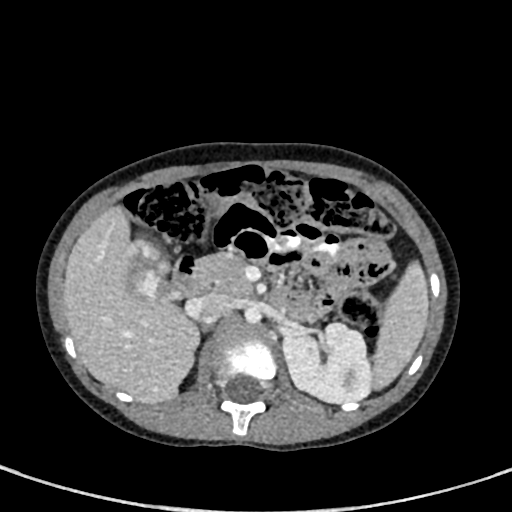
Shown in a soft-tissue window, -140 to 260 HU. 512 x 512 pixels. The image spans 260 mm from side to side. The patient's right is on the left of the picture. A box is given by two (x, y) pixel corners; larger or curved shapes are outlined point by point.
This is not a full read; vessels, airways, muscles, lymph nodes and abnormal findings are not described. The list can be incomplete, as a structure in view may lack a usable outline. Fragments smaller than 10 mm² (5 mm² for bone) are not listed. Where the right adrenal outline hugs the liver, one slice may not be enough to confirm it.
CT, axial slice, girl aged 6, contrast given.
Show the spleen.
Outline (413, 260) (419, 264) (427, 287) (425, 328) (400, 372) (383, 387) (375, 390) (372, 386) (372, 368) (386, 306).
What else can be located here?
Vertebral canal: outline (240, 373) (253, 376) (260, 382) (265, 390) (260, 399) (252, 403) (241, 404) (236, 403) (229, 398) (226, 392) (226, 384) (233, 375)
Liver: outline (115, 206) (123, 211) (128, 228) (129, 239) (123, 254) (127, 257) (139, 255) (155, 263) (133, 276) (135, 289) (149, 299) (167, 299) (195, 324) (199, 333) (200, 340) (193, 352) (195, 362) (177, 385) (177, 395) (171, 399) (144, 402) (104, 384) (82, 362) (70, 333) (64, 303) (64, 279) (72, 249) (88, 225)
Gallbladder: outline (137, 232) (147, 232) (157, 235) (168, 250) (171, 256) (171, 260) (168, 259) (162, 253) (157, 245) (152, 241) (139, 237) (135, 238)
Pancreas: outline (217, 253) (232, 256) (246, 264) (244, 273) (253, 287) (253, 292) (249, 296) (237, 296) (213, 292) (206, 289) (200, 283) (196, 275) (196, 264) (198, 260) (205, 256)
Duodenum: outline (185, 251) (191, 252) (196, 257) (194, 265) (195, 277) (199, 284) (207, 291) (202, 295) (194, 297) (186, 296) (176, 285) (171, 277) (172, 268) (176, 260)
Small bowel: outline (228, 199) (248, 201) (279, 230) (304, 222) (329, 232) (382, 239) (390, 247) (395, 267) (377, 283) (344, 293) (335, 308) (322, 318) (313, 323) (302, 323) (275, 309) (269, 293) (273, 286) (314, 288) (317, 283) (310, 273) (298, 267) (267, 272) (243, 258) (232, 247) (219, 249) (213, 246) (213, 212) (218, 204)
Large bowel: outline (247, 163) (266, 164) (354, 184) (395, 221) (397, 230) (391, 238) (385, 239) (331, 231) (306, 221) (280, 229) (247, 199) (230, 197) (213, 208) (202, 244) (169, 244) (159, 233) (136, 225) (119, 202) (131, 189) (162, 178) (195, 176); outline (354, 290) (363, 290) (368, 292) (382, 305) (383, 313) (381, 325) (377, 338) (374, 341) (371, 341) (358, 328) (342, 319) (338, 314) (338, 306) (341, 298) (348, 292)
Right kidney: outline (137, 239) (144, 240) (153, 244) (165, 257) (170, 265) (168, 270) (159, 278) (156, 294) (154, 297) (148, 297) (141, 293) (134, 283) (134, 278) (138, 274) (153, 268) (156, 265) (156, 262) (138, 253) (127, 255) (124, 252) (126, 247)
Left kidney: outline (336, 322) (358, 331) (365, 343) (371, 388) (359, 401) (331, 403) (302, 391) (294, 383) (286, 365) (282, 350) (284, 338) (305, 334) (315, 338) (323, 363) (328, 356) (325, 328)
Bone: (66, 338)-(75, 357); (117, 392)-(131, 401); outline (227, 400) (244, 405) (260, 401) (264, 404) (265, 408) (262, 412) (256, 412) (251, 416) (247, 423) (245, 434) (240, 435) (233, 431) (232, 414) (222, 409) (221, 407) (222, 403); outline (248, 342) (258, 342) (265, 346) (269, 351) (275, 366) (275, 372) (271, 378) (261, 379) (243, 371) (236, 371) (233, 373) (230, 372) (232, 367) (228, 358) (231, 355) (228, 352) (240, 347) (243, 348) (244, 345); (342, 403)-(358, 410); (409, 356)-(421, 374); (430, 274)-(439, 296)
Body surface (skin): outline (209, 142) (300, 142) (355, 152) (377, 162) (402, 180) (439, 224) (453, 252) (459, 276) (456, 326) (447, 355) (427, 390) (390, 424) (347, 443) (298, 451) (239, 445) (164, 445) (132, 435) (101, 417) (73, 391) (56, 367) (42, 335) (36, 306) (38, 263) (56, 222) (83, 191) (115, 170) (169, 149)